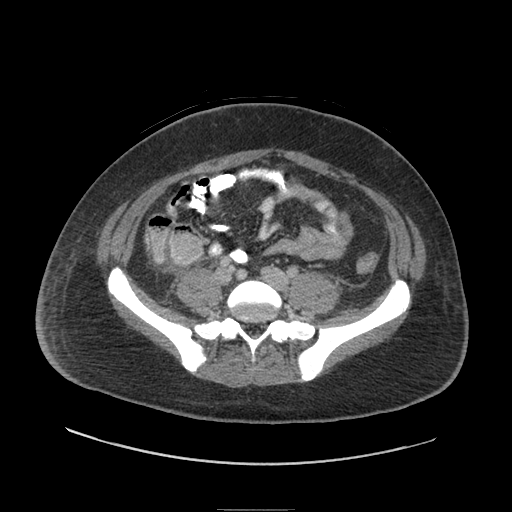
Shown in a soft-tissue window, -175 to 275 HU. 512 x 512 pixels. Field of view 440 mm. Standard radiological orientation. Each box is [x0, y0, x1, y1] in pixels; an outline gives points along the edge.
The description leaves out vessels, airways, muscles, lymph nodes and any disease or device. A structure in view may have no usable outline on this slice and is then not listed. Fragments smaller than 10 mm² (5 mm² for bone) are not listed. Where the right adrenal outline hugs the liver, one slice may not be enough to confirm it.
Transverse CT slice, male, 15 years old, IV and oral contrast given.
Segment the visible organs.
Small intestine: outline 245,167 267,167 292,174 305,186 321,191 338,212 344,210 351,221 353,235 343,256 340,259 310,261 289,253 262,256 263,250 281,238 293,240 301,226 324,232 322,225 326,219 296,197 285,199 274,206 268,222 280,222 282,227 265,240 259,240 257,234 262,213 257,206 277,190 274,184 261,178 244,179 228,186 219,194 218,213 211,218 202,216 210,223 227,224 229,231 209,229 185,208 177,219 168,214 166,204 183,180; outline 213,241 218,241 222,245 221,254 216,256 210,256 207,252 210,243; outline 236,248 241,248 246,252 248,255 247,261 236,263 229,256 229,253. Large intestine at outline 154,212 162,212 176,222 188,222 191,224 198,231 203,242 204,251 202,256 192,263 179,267 156,265 147,246 144,227 146,217; outline 368,251 374,251 379,258 374,269 371,272 362,273 357,269 356,261 362,253. Bones: outline 116,268 125,276 132,291 148,309 160,317 182,325 191,331 190,337 201,347 201,352 205,357 205,360 194,371 187,369 183,365 180,353 167,336 134,313 110,292 108,279 111,272; outline 226,318 231,318 236,321 242,330 252,339 257,339 265,332 268,326 276,320 281,320 287,323 295,320 307,323 314,327 314,332 311,337 307,339 300,339 296,337 292,339 289,336 281,341 273,339 272,335 269,333 256,346 252,354 248,342 238,332 233,338 226,338 220,333 213,339 209,339 202,337 194,329 196,325 207,324 213,321 221,322; outline 247,281 258,281 267,284 279,296 281,300 280,305 278,307 275,307 269,303 244,302 242,304 239,303 230,307 228,305 228,298 230,294 238,285; outline 397,280 404,282 409,292 409,301 405,310 390,320 341,343 331,351 319,372 311,379 304,380 300,369 299,357 318,340 320,329 350,324 369,315 385,299. Skin surface: outline 242,101 288,102 353,120 385,139 426,182 451,230 469,323 463,362 455,378 442,391 396,411 354,419 321,423 230,423 176,415 82,387 62,376 48,362 36,335 38,293 52,249 84,193 116,159 159,127 196,110.